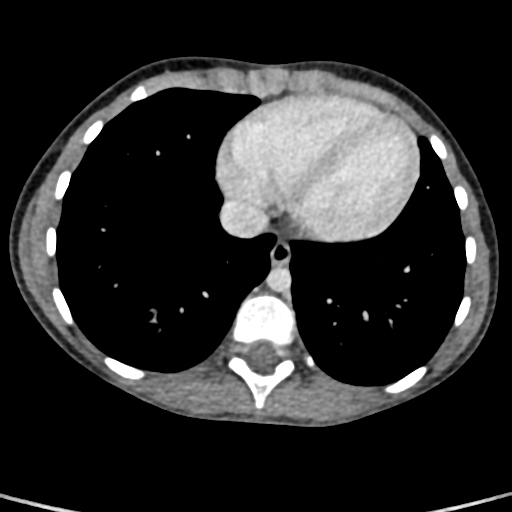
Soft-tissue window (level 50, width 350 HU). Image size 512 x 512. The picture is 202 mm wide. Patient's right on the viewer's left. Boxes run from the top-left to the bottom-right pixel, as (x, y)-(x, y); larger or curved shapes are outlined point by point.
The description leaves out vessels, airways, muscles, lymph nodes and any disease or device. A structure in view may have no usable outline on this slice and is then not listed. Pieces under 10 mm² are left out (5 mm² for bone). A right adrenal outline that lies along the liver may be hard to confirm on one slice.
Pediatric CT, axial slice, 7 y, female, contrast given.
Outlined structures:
- Right lung: outline (172, 88) (257, 99) (256, 105) (225, 130) (215, 151) (213, 181) (221, 196) (215, 215) (221, 228) (232, 238) (252, 240) (270, 234) (275, 240) (267, 253) (269, 268) (265, 276) (239, 302) (227, 330) (211, 352) (183, 369) (159, 371) (125, 363) (109, 355) (82, 330) (60, 286) (56, 246) (64, 196) (90, 145) (104, 127) (127, 108) with a hole (149, 307) (160, 310) (160, 334) (156, 335) (156, 327) (146, 323) (151, 316) (146, 311)
- Heart: outline (306, 94) (344, 95) (375, 104) (396, 116) (413, 134) (418, 166) (411, 191) (395, 216) (371, 235) (334, 241) (288, 233) (244, 210) (225, 193) (219, 182) (219, 153) (230, 131) (264, 104)
- Spinal canal: (248, 343)-(276, 369)
- Esophagus: (271, 241)-(290, 264)
- Left lung: outline (422, 139) (438, 158) (457, 205) (465, 253) (461, 298) (451, 324) (426, 361) (386, 383) (365, 385) (343, 381) (316, 362) (302, 338) (292, 296) (292, 244) (318, 244) (325, 246) (327, 252) (341, 252) (383, 234) (404, 211) (422, 175) (419, 143)
- Skeleton: (46, 228)-(55, 255); (53, 289)-(71, 323); (55, 172)-(70, 198); (84, 121)-(101, 143); (105, 358)-(143, 378); (131, 86)-(146, 100); outline (233, 358) (239, 358) (243, 360) (247, 367) (253, 373) (261, 377) (272, 376) (275, 373) (277, 366) (287, 360) (289, 360) (292, 363) (293, 368) (265, 395) (261, 407) (257, 407) (254, 393) (247, 382) (229, 365); outline (261, 296) (270, 296) (279, 300) (290, 311) (293, 322) (287, 342) (278, 344) (266, 338) (246, 342) (235, 338) (234, 331) (242, 307) (248, 300); (387, 368)-(425, 392); (431, 136)-(446, 158); (455, 186)-(467, 209); (455, 297)-(470, 325); (466, 237)-(475, 262)
- Outer skin contour: outline (182, 56) (213, 56) (256, 63) (333, 60) (357, 64) (400, 82) (437, 115) (477, 177) (491, 213) (499, 254) (497, 297) (491, 320) (479, 344) (462, 365) (430, 389) (354, 421) (325, 427) (264, 425) (198, 419) (161, 409) (97, 375) (48, 334) (26, 304) (10, 263) (10, 224) (22, 188) (54, 139) (97, 96) (143, 66)